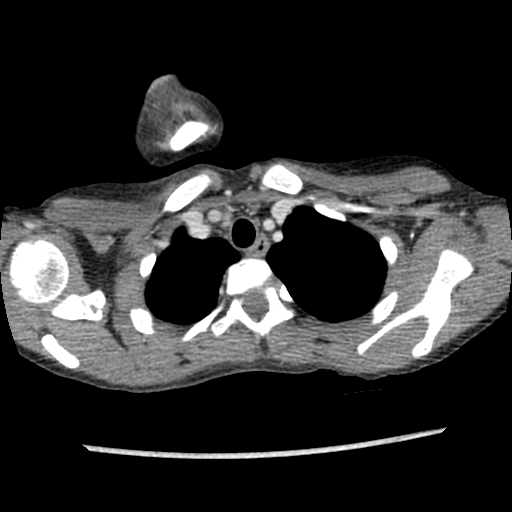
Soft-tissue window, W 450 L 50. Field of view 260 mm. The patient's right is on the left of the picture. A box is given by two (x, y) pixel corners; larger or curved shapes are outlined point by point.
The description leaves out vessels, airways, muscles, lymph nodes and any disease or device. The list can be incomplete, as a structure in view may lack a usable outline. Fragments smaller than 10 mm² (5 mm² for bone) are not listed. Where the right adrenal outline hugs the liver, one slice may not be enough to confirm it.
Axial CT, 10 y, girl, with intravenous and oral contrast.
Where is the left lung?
Outline (300, 206) (366, 233) (379, 247) (385, 262) (385, 277) (375, 302) (364, 313) (339, 321) (318, 318) (295, 301) (267, 261) (270, 249) (284, 238) (286, 219).
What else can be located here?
Right lung: outline (179, 229) (196, 240) (220, 238) (239, 255) (221, 275) (214, 306) (206, 315) (190, 323) (162, 319) (146, 301) (146, 290) (156, 261) (172, 244)
Vertebral canal: (242, 291)-(268, 316)
Esophagus: (248, 233)-(269, 256)
Bone: outline (39, 240) (49, 242) (62, 254) (67, 264) (67, 282) (54, 298) (43, 302) (34, 302) (28, 301) (20, 295) (12, 282) (10, 266) (14, 252) (20, 244) (32, 244); outline (46, 335) (52, 336) (65, 350) (74, 356) (78, 362) (77, 365) (74, 367) (69, 367) (54, 357) (45, 348) (42, 342) (43, 338); (53, 292)-(104, 319); (131, 309)-(151, 333); (140, 255)-(155, 275); outline (202, 175) (208, 178) (207, 184) (193, 199) (178, 209) (169, 209) (166, 206) (168, 198) (177, 188) (185, 182); outline (190, 122) (202, 124) (205, 127) (205, 130) (185, 146) (179, 149) (174, 148) (171, 144) (173, 137) (182, 126); outline (282, 287) (289, 295) (289, 298) (283, 300) (282, 304) (291, 315) (289, 318) (275, 324) (267, 331) (259, 332) (249, 327) (241, 320) (235, 319) (219, 334) (216, 334) (209, 326) (193, 336) (187, 337) (188, 332) (207, 316) (214, 313) (212, 318) (213, 323) (223, 318) (234, 301) (237, 301) (240, 304) (252, 321) (259, 322) (268, 312) (270, 307) (266, 291) (269, 288) (278, 290); (228, 259)-(269, 293); (264, 166)-(301, 193); (316, 204)-(342, 219); outline (445, 250) (450, 250) (465, 258) (471, 266) (471, 271) (452, 288) (449, 296) (449, 313) (435, 335) (430, 349) (422, 355) (413, 353) (414, 347) (423, 339) (428, 328) (427, 318) (423, 315) (416, 315) (390, 328) (364, 351) (360, 352) (358, 348) (363, 342) (397, 317) (413, 309) (424, 298) (438, 267) (440, 256); (374, 294)-(396, 322); (380, 238)-(397, 261)
Body surface (skin): outline (165, 76) (178, 78) (208, 99) (218, 111) (222, 131) (211, 157) (223, 166) (237, 167) (271, 158) (331, 162) (380, 155) (411, 155) (435, 162) (463, 182) (498, 198) (510, 211) (511, 229) (510, 300) (502, 313) (441, 361) (418, 371) (379, 379) (362, 379) (327, 371) (245, 372) (165, 392) (131, 393) (73, 381) (33, 363) (19, 349) (1, 302) (1, 215) (14, 208) (37, 204) (68, 188) (102, 182) (130, 182) (147, 177) (151, 170) (136, 146) (135, 126) (148, 89)